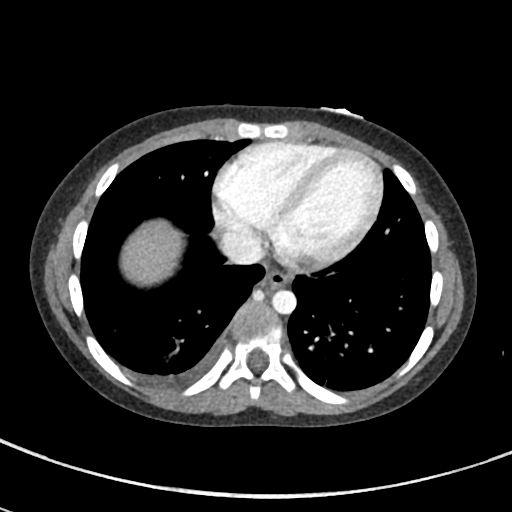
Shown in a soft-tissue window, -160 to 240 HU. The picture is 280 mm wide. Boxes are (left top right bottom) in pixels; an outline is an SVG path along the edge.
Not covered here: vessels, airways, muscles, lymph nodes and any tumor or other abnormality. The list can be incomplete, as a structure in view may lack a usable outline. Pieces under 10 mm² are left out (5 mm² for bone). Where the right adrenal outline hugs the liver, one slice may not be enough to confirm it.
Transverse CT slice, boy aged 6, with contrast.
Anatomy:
- Right lung: outline M196 140L230 144L240 140L247 142L215 170L209 190L210 229L189 231L166 213L144 216L119 242L113 267L115 274L134 295L157 294L174 282L186 267L193 249V238L204 236L223 259L222 266L256 264L263 269V276L252 285L227 324L190 367L177 372L168 368L186 341L188 336L184 334L171 337L173 348L161 356L164 364L161 372L138 371L124 364L100 342L86 313L82 291V253L88 229L102 195L121 172L151 152Z; 67.7 cm²
- Liver: outline M158 217L167 220L186 236L185 252L180 267L167 281L157 287L143 289L123 279L117 266L118 258L129 234L143 222Z; 11.0 cm²
- Heart: outline M276 142L354 150L369 157L381 170L382 195L371 226L345 255L323 267L297 271L245 253L225 238L214 219L212 188L224 164L250 145Z; 52.5 cm²
- Spinal canal: (246 348 269 373)
- Esophagus: (268 271 287 288)
- Left lung: outline M385 169L392 171L411 196L423 220L425 239L432 257L429 314L409 357L390 377L366 389L334 391L310 379L290 349L285 324L296 305L291 283L297 274L313 272L337 261L361 240L376 218Z; 59.3 cm²
- Bones: (68 276 82 314); (73 222 87 257); outline M89 337L95 340L104 353L118 368L129 383H124L117 379L98 363L89 350L87 342V339Z; (96 165 117 195); outline M225 350H227L231 354V359L222 369L217 379L207 388L197 393L187 395L185 392L200 380L215 365Z; outline M273 329H279L280 331L278 338L280 350L278 356L279 363L291 379L294 385L293 388L288 391L275 379L270 378L265 380L262 378V374L270 364V357L260 346L252 348L247 352L245 357V364L252 376L249 379L240 376L233 380L227 387H221L220 383L222 379L228 373L236 360V347L239 344H248L250 341L257 338H263Z; (238 124 259 137); (250 387 259 398); (264 125 287 137); outline M286 354L289 355L294 365L312 382L343 398L345 401L342 403H328L318 399L306 391L300 384L299 374L296 369L284 361V356Z; (394 166 415 193); outline M428 327H430L432 330V336L427 348L420 358L407 371L400 374L409 363L410 357L415 347L423 332Z; (425 221 438 251); (431 272 442 304)
- Skin surface: outline M212 104L347 110L406 140L439 173L455 198L471 237L476 266L475 306L467 333L455 356L435 381L411 401L377 417L335 426L185 425L149 418L110 401L87 384L59 352L38 312L29 273L34 231L48 199L89 150L122 126L164 110Z